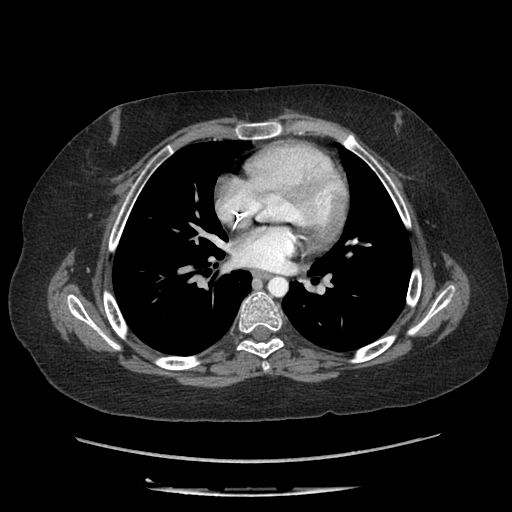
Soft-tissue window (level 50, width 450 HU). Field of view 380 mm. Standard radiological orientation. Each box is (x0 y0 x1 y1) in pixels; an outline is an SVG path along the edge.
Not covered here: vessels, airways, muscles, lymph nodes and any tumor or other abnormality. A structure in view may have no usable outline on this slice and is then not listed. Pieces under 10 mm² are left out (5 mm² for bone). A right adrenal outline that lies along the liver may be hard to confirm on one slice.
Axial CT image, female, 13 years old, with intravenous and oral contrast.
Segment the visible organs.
Right breast: outline M202 90L223 91L227 99V113L180 127L115 174L97 173L80 160L77 152L80 133L108 110L165 94Z; 37.6 cm². Right lung: outline M223 141L250 144L219 174L213 186V209L227 237L224 240L188 222L197 233L190 238L196 245L200 238H205L221 250L223 256L207 257L210 270L207 275L197 273L192 263L178 267L175 273L178 276L192 272L186 283H194L207 291L213 277L215 282L225 274L244 270L251 275V288L241 300L231 324L216 341L190 355L165 353L145 343L124 317L112 283L114 257L130 213L158 168L181 148L201 142Z; 103.4 cm². Heart at outline M281 138H301L334 147L350 194L341 234L305 271L296 275L264 268L236 267L230 256L228 234L214 206L216 180L228 164L256 146Z; 80.9 cm². Esophagus: (252 269 272 279). The spinal canal is at (253 325 269 340). Left lung: outline M339 146L361 159L378 178L407 233L411 250V271L402 309L377 338L345 351L328 349L312 342L292 324L282 308V300L294 282L319 296L334 286L331 272L314 281L309 270L340 239L350 211V185Z with a hole M356 236L360 241L372 244L367 248L343 245Z with a hole M349 250L354 254L347 259L344 256Z; 74.8 cm². Left breast at outline M306 85L361 89L403 105L443 143L449 157L447 171L436 179L409 175L348 127L304 113L298 105V93Z; 39.4 cm². The bones are at outline M70 295L74 296L79 300L89 318L103 334L119 347L117 349L113 347L91 325L82 319L76 317L72 313L68 304V296Z; outline M105 293L109 294L113 298L121 314L125 324V333L123 337L116 332L108 319L104 307Z; outline M165 146H169L172 152L162 159L151 174L148 176L129 210L116 245L113 249H110V236L115 221L118 219L120 208L124 202L126 194L133 186V183L139 178L149 160Z; (156 356 198 369); (234 122 280 139); outline M273 339L280 340L283 345L271 351L265 357L257 353L248 351L246 349L237 348L243 341H250L256 344H266Z; (238 292 281 332); (262 362 269 369); outline M349 136H352L359 145L365 150H368L371 155L385 168L391 183L395 186L399 194L403 198V201L409 213V225H407L403 221L391 195L377 175L356 153L344 144V141Z; outline M389 336H393V340L390 345L381 353L364 361H353L361 348Z; (407 270 421 305); outline M448 286L453 287L452 299L433 314L415 332L409 333V331L412 328L417 326L426 317L437 298Z. The skin surface is at outline M299 84L358 88L400 102L432 129L463 170L497 238L509 293L497 338L483 369L458 389L414 405L271 421H158L114 415L84 405L57 390L16 336L8 309L10 282L22 250L24 209L36 183L51 162L81 130L120 104L175 92Z.